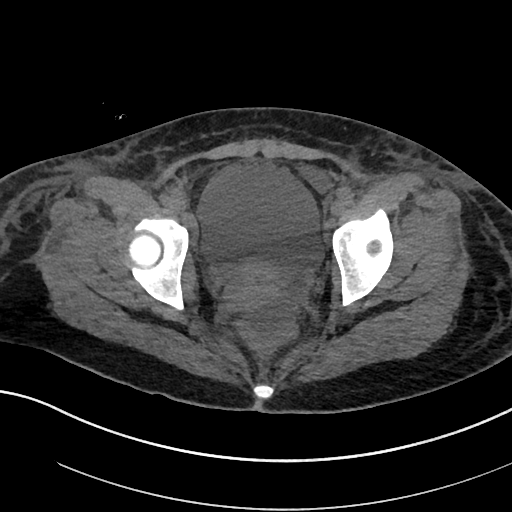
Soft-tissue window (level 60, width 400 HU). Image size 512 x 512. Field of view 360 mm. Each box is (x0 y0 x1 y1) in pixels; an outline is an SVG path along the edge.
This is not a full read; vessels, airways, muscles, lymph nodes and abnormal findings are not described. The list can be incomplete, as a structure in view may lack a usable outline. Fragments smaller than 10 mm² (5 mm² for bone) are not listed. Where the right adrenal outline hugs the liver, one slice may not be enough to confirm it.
Transverse CT slice, female, 15 years old.
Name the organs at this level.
Small intestine, urinary bladder, rectum, uterus and cervix, gonads (ovaries), right femoral head and left femoral head.
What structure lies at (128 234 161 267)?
Right femoral head.
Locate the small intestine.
Outline M187 210L191 211L194 214L198 224L199 235L197 242L195 244H193V240L189 229L180 218L181 214Z.
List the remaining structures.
- Urinary bladder: (217 232 323 269)
- Rectum: (236 318 298 357)
- Uterus and cervix: outline M248 261L266 262L286 269L291 274L290 291L284 299L277 303L231 314L224 305L222 289L237 266Z
- Gonads (ovaries): (169 187 185 197); (336 185 353 199)
- Left femoral head: (366 239 382 257)
- Other bones: outline M143 219H171L185 228L187 232L188 245L179 282L183 303L181 309L152 296L132 273L134 267L148 268L155 265L164 252V244L160 237L146 229L137 230L135 228Z; (255 386 272 397); outline M379 209L383 210L386 215L392 236L393 247L389 265L370 291L344 305L342 303V278L332 243L333 235L337 229L349 221L367 219Z with a hole M374 238L382 242L383 249L372 258L367 254L365 245Z
- Skin surface: outline M257 106L323 112L378 126L442 156L510 206L511 356L436 391L367 409L341 413H263L188 405L111 381L41 349L0 342L1 176L41 160L87 150L190 114Z